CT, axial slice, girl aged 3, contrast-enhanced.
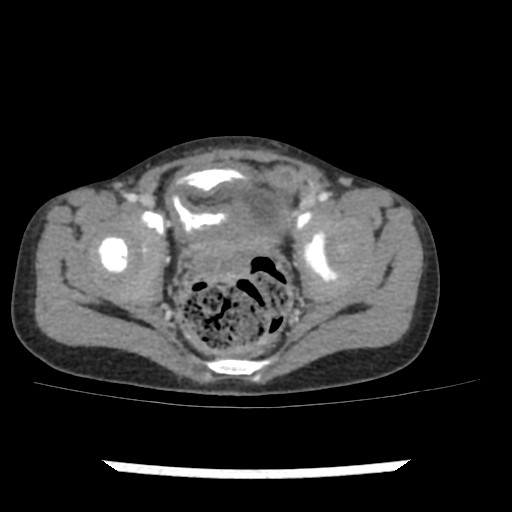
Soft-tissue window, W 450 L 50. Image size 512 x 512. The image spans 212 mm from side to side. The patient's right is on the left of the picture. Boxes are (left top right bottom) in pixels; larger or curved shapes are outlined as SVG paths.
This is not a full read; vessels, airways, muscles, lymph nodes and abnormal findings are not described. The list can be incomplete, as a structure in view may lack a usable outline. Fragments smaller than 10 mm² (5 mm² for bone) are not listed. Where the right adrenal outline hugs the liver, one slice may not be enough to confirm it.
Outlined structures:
The right femoral head is at (98 236 127 273). Urinary bladder: outline M228 161L244 162L256 170L254 175L237 185L227 197V203L237 218V225L212 235L191 240L179 239L172 224L165 195L171 177L185 166Z. Rectum: outline M256 254L274 257L291 277L293 299L283 330L270 344L248 353L215 356L199 351L185 338L175 316L176 296L181 283L202 270L239 272Z. The uterus and cervix are at (199 238 247 258). Small intestine at outline M279 164H288L297 169V190L291 203L289 217L283 228L276 233L262 234L252 229L243 220L229 200L241 185L266 169Z. Left femoral head at (330 235 351 261). Other bones: (142 211 163 233); (208 359 268 374); (297 212 310 227); outline M319 233L323 234V253L325 256L327 266L336 275L334 279L325 280L312 268L307 262L304 255L306 245L312 241L313 237L316 234Z. Skin surface at outline M215 136H254L289 144L392 190L420 213L431 232L437 253L439 295L429 335L408 364L378 379L322 391L267 397H208L76 377L46 364L24 345L14 328L11 296L20 244L38 210L62 193L118 174L162 150Z.